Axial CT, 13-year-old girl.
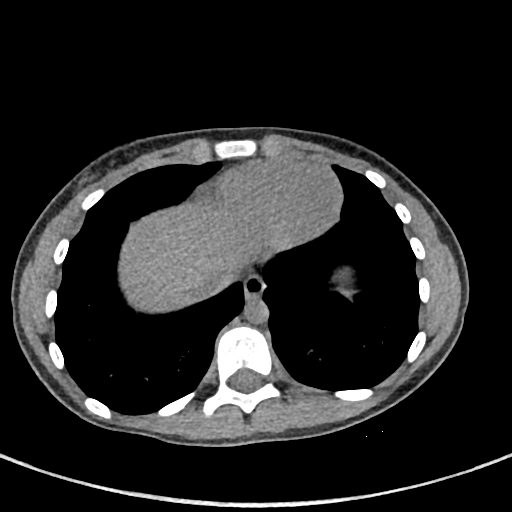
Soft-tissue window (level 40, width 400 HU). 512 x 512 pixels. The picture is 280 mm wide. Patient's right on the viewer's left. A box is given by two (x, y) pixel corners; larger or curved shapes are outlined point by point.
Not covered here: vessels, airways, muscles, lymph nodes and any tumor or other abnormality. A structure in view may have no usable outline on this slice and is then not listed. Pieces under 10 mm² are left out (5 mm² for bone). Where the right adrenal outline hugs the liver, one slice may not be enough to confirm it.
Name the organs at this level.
Spinal canal, right lung, left lung, heart, esophagus, right breast, liver and stomach.
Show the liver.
Outline (204, 199) (229, 203) (252, 218) (264, 235) (265, 252) (206, 299) (162, 311) (147, 312) (135, 308) (124, 297) (118, 273) (122, 249) (130, 231) (140, 220) (155, 212).
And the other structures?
Spinal canal: (228, 369)-(265, 392)
Right lung: outline (209, 162) (217, 163) (218, 169) (195, 184) (178, 203) (152, 209) (127, 224) (115, 260) (115, 287) (124, 306) (134, 316) (175, 314) (217, 296) (236, 283) (243, 291) (243, 306) (217, 332) (211, 360) (192, 391) (148, 413) (117, 411) (91, 397) (76, 382) (56, 342) (58, 291) (70, 243) (80, 232) (88, 211) (107, 192) (131, 176) (163, 166) (201, 166)
Left lung: outline (337, 166) (364, 176) (379, 190) (401, 221) (403, 235) (415, 257) (419, 296) (417, 332) (403, 360) (378, 383) (356, 389) (323, 389) (295, 379) (272, 344) (268, 325) (270, 308) (264, 300) (264, 291) (268, 287) (264, 269) (268, 263) (323, 236) (342, 219) (345, 196) (335, 171) with a hole (342, 260) (352, 260) (360, 273) (363, 290) (353, 304) (335, 292) (329, 292) (324, 284) (329, 269)
Heart: outline (260, 159) (303, 160) (332, 169) (342, 189) (342, 207) (334, 223) (311, 239) (288, 248) (275, 249) (260, 222) (244, 208) (220, 197) (198, 197) (195, 194) (217, 173)
Esophagus: (245, 275)-(263, 299)
Right breast: outline (137, 143) (143, 144) (143, 147) (140, 151) (109, 171) (86, 183) (75, 191) (76, 185) (81, 175) (86, 170) (90, 168) (98, 170) (111, 160) (121, 158) (130, 146)
Stomach: (333, 267)-(352, 287)
Skeleton: (45, 291)-(56, 316); (49, 343)-(63, 368); (54, 240)-(68, 263); (82, 190)-(103, 209); (85, 398)-(109, 417); (159, 393)-(193, 416); outline (239, 327) (247, 327) (263, 336) (267, 344) (271, 367) (267, 374) (262, 374) (250, 367) (239, 367) (227, 377) (225, 385) (236, 392) (250, 394) (267, 384) (271, 384) (279, 394) (260, 400) (249, 412) (234, 403) (223, 403) (207, 415) (204, 412) (204, 404) (217, 393) (220, 386) (217, 361) (220, 339) (226, 332); (216, 141)-(255, 157); (336, 389)-(371, 400); (366, 171)-(385, 187); (396, 204)-(410, 222); (408, 332)-(425, 361); (410, 238)-(424, 258); (419, 278)-(429, 301)
Outer skin contour: outline (250, 126) (314, 130) (358, 142) (390, 161) (431, 200) (453, 231) (467, 269) (468, 301) (455, 344) (431, 376) (404, 399) (373, 417) (323, 435) (227, 447) (198, 447) (113, 431) (86, 421) (43, 385) (16, 338) (11, 308) (12, 278) (18, 253) (30, 228) (52, 198) (81, 168) (118, 144) (153, 134)